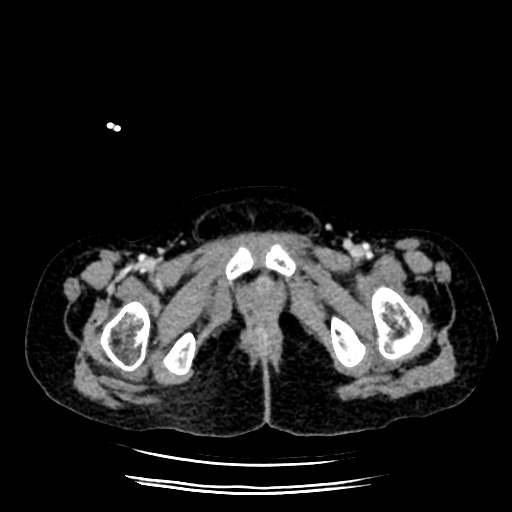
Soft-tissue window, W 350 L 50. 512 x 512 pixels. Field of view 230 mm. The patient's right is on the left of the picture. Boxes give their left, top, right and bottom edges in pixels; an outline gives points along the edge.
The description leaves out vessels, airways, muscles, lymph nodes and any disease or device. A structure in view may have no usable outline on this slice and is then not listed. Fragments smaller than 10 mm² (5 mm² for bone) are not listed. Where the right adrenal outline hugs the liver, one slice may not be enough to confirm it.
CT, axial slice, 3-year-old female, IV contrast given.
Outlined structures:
Right proximal femur: outline (131, 301) (140, 302) (144, 306) (149, 315) (150, 329) (146, 353) (142, 363) (132, 371) (125, 371) (119, 368) (106, 355) (100, 345) (99, 338) (105, 325) (125, 304)
Rectum: left=246, top=290, right=277, bottom=316
Left proximal femur: outline (379, 286) (386, 286) (395, 291) (423, 324) (423, 333) (419, 343) (410, 353) (395, 360) (383, 357) (378, 351) (379, 334) (372, 315) (371, 300)
Other bones: left=163, top=333, right=195, bottom=374; outline (241, 247) (245, 248) (249, 252) (253, 263) (249, 269) (229, 279) (226, 275) (226, 267); left=265, top=244, right=295, bottom=275; left=331, top=317, right=365, bottom=366
Outer skin contour: outline (250, 185) (296, 188) (380, 226) (426, 230) (455, 243) (475, 267) (495, 323) (491, 352) (470, 392) (456, 405) (432, 415) (329, 437) (305, 437) (272, 429) (224, 438) (165, 430) (128, 431) (86, 418) (53, 400) (34, 378) (25, 354) (30, 305) (50, 261) (80, 239) (97, 234) (139, 236) (198, 196)